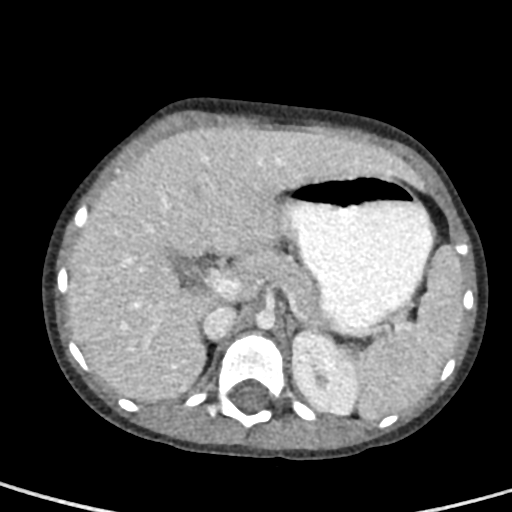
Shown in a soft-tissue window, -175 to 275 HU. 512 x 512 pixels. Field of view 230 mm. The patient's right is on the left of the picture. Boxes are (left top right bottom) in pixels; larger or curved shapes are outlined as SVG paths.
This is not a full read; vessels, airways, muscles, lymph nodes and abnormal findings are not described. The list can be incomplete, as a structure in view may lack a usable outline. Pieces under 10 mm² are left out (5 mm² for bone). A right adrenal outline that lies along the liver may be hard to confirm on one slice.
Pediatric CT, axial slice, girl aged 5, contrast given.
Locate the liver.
Outline M194 129L311 133L370 144L402 158L421 176L424 188L373 170L291 181L277 187L271 195L276 228L273 243L235 256L207 252L193 256L169 249L167 256L181 286L204 285L216 292L220 299L198 320L205 356L193 383L169 399L138 401L112 388L86 357L70 299L72 262L86 225L109 186L151 146L173 134Z.
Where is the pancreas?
Outline M266 247L283 250L309 276L318 293L321 313L328 323L324 331H313L308 327L289 288L282 281L269 279L256 296L245 302L240 300L239 295L246 285L236 272L233 261L246 253Z.
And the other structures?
Spleen: outline M445 244L457 257L461 284L459 324L451 352L420 398L402 409L367 421L357 411L363 389L360 354L381 336L403 333L415 325L420 298L428 289L430 261Z
Stomach: outline M352 173L382 174L401 182L420 200L437 233V243L417 296L399 313L371 327L341 325L330 321L324 314L316 283L302 264L280 244L273 199L275 192L288 184Z
Left kidney: outline M305 330L317 334L328 333L336 344L348 346L357 354L361 389L348 415L318 410L300 391L292 371V340Z
Bones: (58 268 67 292); (69 342 87 369); (75 207 87 226); (119 399 137 411); (186 393 205 406); (209 407 215 415); outline M249 335H259L274 344L281 356L283 385L276 396L260 381L248 377L234 384L225 393V396L245 415H253L262 410L270 413L266 421H259L247 427L239 420L223 413L219 377L228 348L236 340Z; (294 401 314 420); (379 415 397 427); (441 360 454 379); (456 244 467 254); (463 290 473 308)
Skin surface: outline M195 97L274 102L368 116L398 128L419 142L449 177L483 249L488 283L487 316L477 355L465 379L448 402L416 431L386 445L346 457L318 461L195 453L144 439L110 423L80 397L62 372L48 338L42 305L44 259L56 221L79 183L120 140L160 108Z